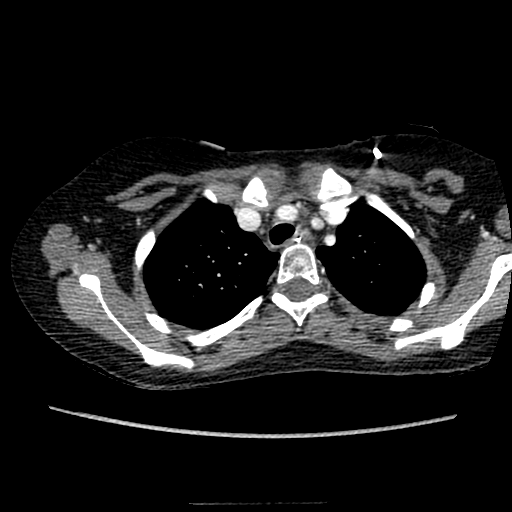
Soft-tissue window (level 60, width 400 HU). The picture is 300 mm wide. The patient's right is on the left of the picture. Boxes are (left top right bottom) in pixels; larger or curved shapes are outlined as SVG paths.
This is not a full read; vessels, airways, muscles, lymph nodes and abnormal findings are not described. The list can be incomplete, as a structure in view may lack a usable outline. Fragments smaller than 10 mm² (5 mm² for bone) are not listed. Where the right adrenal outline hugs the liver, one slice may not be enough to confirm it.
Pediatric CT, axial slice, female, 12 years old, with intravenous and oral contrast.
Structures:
Right breast: outline M151 137L183 138L219 150L221 155L210 167L187 175L170 171L155 173L114 194H89L79 188L77 176L96 160L128 142Z
Right lung: outline M202 200L226 206L241 230L254 234L269 252L276 253L278 257L262 289L233 316L209 327H192L173 321L160 312L144 281V266L162 233Z; (270 224 291 243)
Vertebral canal: (286 277 310 299)
Esophagus: (293 229 311 244)
Left lung: outline M360 205L368 206L390 220L410 240L423 262V282L412 301L398 313H375L353 303L331 281L326 266L316 254L320 246L331 247L336 243L338 227L350 211Z
Left breast: outline M392 135L430 136L487 158L495 164L502 199L491 200L479 195L462 176L451 169L433 168L417 177L386 168L350 165L342 163L338 158V153L343 148L371 137Z
Bone: outline M86 273L94 275L98 278L100 282V293L102 295V299L112 315L128 333L150 349L157 352L173 354L176 356L187 358L193 363V365L188 368L178 363H164L155 365L145 361L138 347L108 316L98 297L90 289L80 284L79 277L82 274Z; outline M150 232L154 236V243L141 264L138 266L136 263V250L143 237Z; (146 314 169 333); outline M258 297L261 298V301L255 309L252 316L226 335L203 346H198L189 339L191 335L200 334L202 332H205L229 321Z; (204 189 217 202); (242 177 267 207); outline M276 292L285 296L291 302H303L308 298L318 294H323L327 299L324 302L319 303L312 308L305 315L301 324L299 325L297 321L287 311L282 309L272 300V296Z; (278 244 318 284); (318 168 351 197); outline M370 195L378 197L405 222L411 228L413 232V237H411L388 216L371 205L368 202V196Z; (390 318 411 331); outline M506 254H510V268L497 282L492 292L494 294L491 295L471 317L463 331L462 339L459 343L452 347L444 348L441 345L443 337L439 335L428 338L425 341L408 343L400 348L395 347V343L399 339L445 326L459 318L484 293L490 277L491 265L496 258Z; (419 283 434 307)
Body surface (skin): outline M386 134L438 136L489 157L496 164L501 191L510 210V302L491 354L476 369L448 375L403 377L304 370L195 389H145L119 381L71 355L40 328L18 296L10 260L22 227L47 196L115 146L148 136H177L230 150L291 151L323 148Z